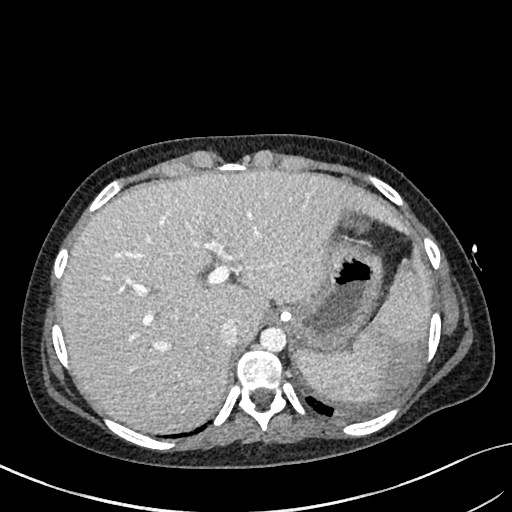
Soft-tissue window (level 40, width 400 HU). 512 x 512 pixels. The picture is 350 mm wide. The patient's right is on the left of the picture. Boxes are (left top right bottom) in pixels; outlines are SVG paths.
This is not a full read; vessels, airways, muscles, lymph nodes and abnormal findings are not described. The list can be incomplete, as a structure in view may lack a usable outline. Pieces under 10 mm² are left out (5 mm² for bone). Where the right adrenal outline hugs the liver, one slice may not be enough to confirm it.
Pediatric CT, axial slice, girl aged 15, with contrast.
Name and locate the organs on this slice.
[{"structure": "spinal canal", "location": ["(251 387 272 404)"]},
{"structure": "esophagus", "location": ["(264 305 301 331)"]},
{"structure": "liver", "location": ["outline M238 170H295L322 174L355 184L384 201L407 223L421 247L431 289L429 316L412 257V240L385 222L362 213L345 212L333 233L329 264L320 289L311 298L298 303L265 301L267 312L263 322L255 335L235 352L225 395L204 422L187 431L171 434L147 433L124 425L88 397L78 383L68 358L60 320L59 290L76 239L88 222L120 194L183 176Z"]},
{"structure": "spleen", "location": ["outline M405 258L415 269L424 304L422 336L409 381L393 398L375 406L347 407L325 399L302 376L295 360L296 351L310 350L321 354L345 351L382 307Z"]},
{"structure": "stomach", "location": ["outline M336 239L365 246L381 257L384 275L377 305L364 327L343 348L319 352L298 347L293 342L292 332L303 318V309L299 304L313 299L322 289Z"]},
{"structure": "large intestine", "location": ["(339 212 376 235)"]},
{"structure": "bones", "location": ["outline M55 325L59 327L64 341L67 355L66 366L60 361L57 356L53 344L52 329Z", "(54 249 68 277)", "outline M113 182L117 183L119 188L118 190L99 207L91 210L90 207L94 200L107 186Z", "outline M106 420L112 421L158 442L171 443L173 445L165 449H156L134 443L123 438L111 430L107 425Z", "outline M251 351H267L278 359L281 369L277 378V388L285 404L269 418L267 426L263 430L258 421L239 404L242 398L240 392L227 417L220 424L216 425L214 421L223 407L230 390L234 386H237L240 391L243 389L242 382L238 376V363L246 353Z with a hole M259 386L274 387L276 389V395L271 408L264 413L255 411L254 405L248 397V391Z", "(221 164 244 170)", "outline M285 383H288L291 386L299 404L303 409V413H300L293 406L283 389Z", "outline M393 410H395L396 412L394 416L385 425L375 431L365 433L362 435L348 434L344 431V429L347 426L375 419Z", "outline M371 178L379 180L394 190L400 197L401 203L397 204L382 193L371 180Z", "outline M426 238L434 243L439 251L440 259L439 264L436 268L430 261L425 249L424 240Z", "(428 314 440 359)"]},
{"structure": "skin surface", "location": ["outline M246 134H303L352 144L390 164L424 195L473 262L493 333L495 357L488 382L469 399L437 411L385 441L308 463L251 469L158 467L102 455L69 441L51 428L36 408L24 376L20 351V328L28 285L53 223L83 181L121 154L167 140Z"]}]